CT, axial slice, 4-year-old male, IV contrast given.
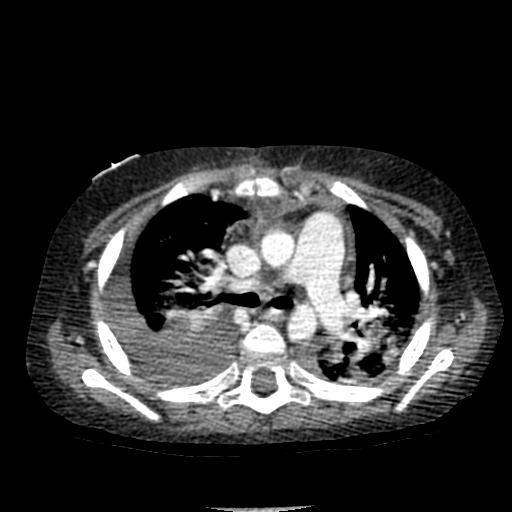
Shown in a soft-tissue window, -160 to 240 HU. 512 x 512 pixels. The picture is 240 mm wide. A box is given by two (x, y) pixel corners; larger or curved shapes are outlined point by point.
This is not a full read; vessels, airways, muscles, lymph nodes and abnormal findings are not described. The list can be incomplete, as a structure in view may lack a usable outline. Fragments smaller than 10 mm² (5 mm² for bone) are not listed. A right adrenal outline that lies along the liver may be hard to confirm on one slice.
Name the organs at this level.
Right lung, heart, spinal canal, esophagus and left lung.
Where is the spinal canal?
Outline (260, 369) (268, 369) (272, 372) (275, 378) (275, 386) (272, 390) (262, 392) (254, 388) (252, 384) (252, 378) (253, 375).
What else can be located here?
- Right lung: outline (192, 194) (235, 205) (245, 216) (225, 229) (216, 247) (189, 249) (179, 256) (187, 264) (187, 269) (169, 280) (160, 311) (163, 321) (158, 328) (153, 328) (139, 311) (132, 291) (130, 265) (133, 251) (140, 234) (160, 210)
- Heart: outline (299, 202) (327, 204) (344, 215) (352, 240) (352, 256) (344, 275) (330, 285) (283, 290) (267, 283) (257, 271) (251, 253) (252, 236) (266, 215)
- Esophagus: (261, 310)-(286, 322)
- Left lung: outline (349, 205) (376, 214) (405, 248) (421, 291) (419, 312) (405, 339) (389, 334) (382, 323) (385, 311) (375, 304) (364, 306) (353, 287) (354, 252) (345, 213)
- Bones: outline (90, 369) (96, 371) (114, 387) (137, 400) (146, 408) (157, 415) (157, 418) (150, 418) (133, 406) (127, 400) (108, 389) (103, 387) (93, 387) (87, 385) (84, 382) (82, 375) (86, 370); outline (118, 232) (122, 232) (123, 234) (121, 248) (113, 266) (101, 285) (98, 280) (98, 268) (100, 260) (108, 244); outline (99, 323) (102, 323) (107, 326) (124, 353) (128, 367) (127, 373) (123, 373) (120, 371) (112, 363) (104, 351) (98, 333); outline (234, 363) (238, 371) (237, 379) (224, 389) (224, 392) (229, 392) (238, 387) (242, 383) (243, 372) (251, 367) (250, 390) (259, 398) (266, 398) (278, 390) (276, 373) (272, 368) (279, 366) (283, 370) (285, 380) (292, 387) (302, 389) (309, 395) (308, 403) (289, 401) (266, 413) (242, 403) (234, 403) (224, 407) (218, 402) (219, 394) (205, 402) (200, 400) (178, 402) (165, 399) (161, 395) (175, 388) (196, 386) (207, 382); (164, 184)-(186, 203); outline (256, 178) (267, 178) (272, 181) (277, 186) (277, 193) (273, 195) (257, 195) (248, 193) (238, 193) (236, 191) (237, 188) (243, 182) (251, 181); outline (258, 325) (269, 326) (278, 334) (284, 344) (280, 351) (258, 351) (250, 349) (244, 345) (243, 342) (247, 335); outline (293, 362) (306, 372) (326, 382) (342, 386) (361, 386) (366, 388) (375, 388) (378, 389) (379, 392) (367, 401) (359, 402) (341, 401) (336, 399) (317, 397) (310, 389) (300, 383) (290, 373) (290, 367); (331, 182)-(364, 206); outline (445, 349) (449, 350) (453, 356) (450, 364) (446, 368) (436, 371) (426, 379) (405, 405) (399, 409) (398, 406) (403, 402) (404, 397) (429, 369) (435, 357) (442, 350); outline (426, 323) (429, 324) (429, 334) (425, 346) (413, 365) (405, 373) (401, 373) (400, 364) (402, 355) (412, 340) (415, 332); outline (407, 239) (410, 239) (418, 247) (425, 259) (428, 278) (427, 289) (425, 289) (422, 286) (416, 275) (408, 255) (408, 245) (406, 242)
- Skin surface: outline (281, 144) (345, 145) (393, 154) (428, 170) (457, 196) (478, 234) (501, 305) (497, 338) (469, 393) (440, 417) (406, 429) (333, 441) (255, 446) (129, 439) (76, 424) (56, 412) (32, 378) (26, 360) (26, 342) (50, 240) (75, 199) (100, 172) (130, 156) (192, 146)